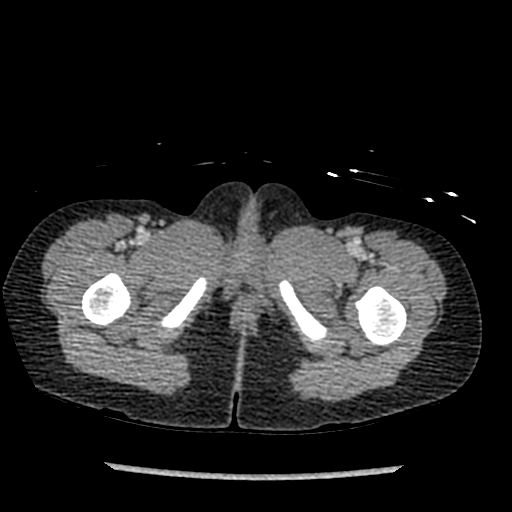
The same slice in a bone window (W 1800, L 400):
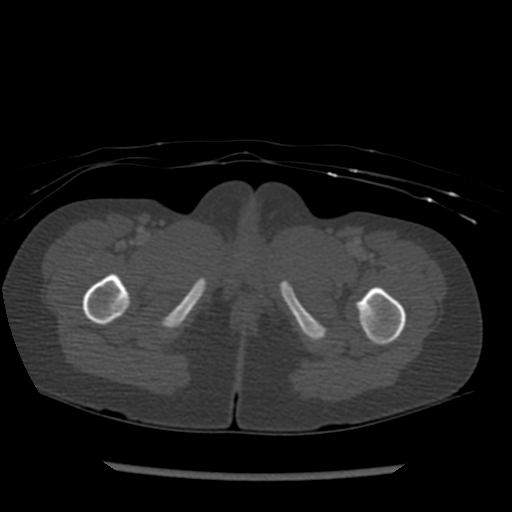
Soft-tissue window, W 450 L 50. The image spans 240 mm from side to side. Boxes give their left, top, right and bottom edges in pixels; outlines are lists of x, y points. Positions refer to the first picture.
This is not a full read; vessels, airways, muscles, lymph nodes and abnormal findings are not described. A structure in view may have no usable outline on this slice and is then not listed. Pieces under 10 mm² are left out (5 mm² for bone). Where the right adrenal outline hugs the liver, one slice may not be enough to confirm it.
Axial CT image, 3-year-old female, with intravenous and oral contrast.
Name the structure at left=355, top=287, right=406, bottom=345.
Upper left femur.
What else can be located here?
Upper right femur: left=82, top=272, right=129, bottom=324
Remaining bones: outline (201, 277) (205, 279) (205, 289) (193, 308) (186, 316) (186, 318) (178, 326) (167, 327) (163, 325) (163, 319) (182, 300) (194, 283); outline (283, 280) (286, 280) (292, 287) (295, 296) (305, 310) (325, 328) (326, 332) (323, 337) (317, 340) (312, 340) (300, 329) (295, 317) (281, 295) (279, 284)
Body surface (skin): outline (230, 182) (278, 184) (290, 189) (320, 216) (352, 213) (386, 216) (428, 228) (450, 243) (469, 272) (481, 317) (479, 354) (464, 383) (447, 398) (427, 407) (384, 419) (331, 425) (292, 435) (260, 434) (236, 428) (213, 432) (156, 428) (110, 411) (72, 405) (45, 393) (26, 367) (1, 300) (1, 282) (30, 232) (54, 211) (76, 202) (144, 199) (182, 211) (193, 207) (216, 187)